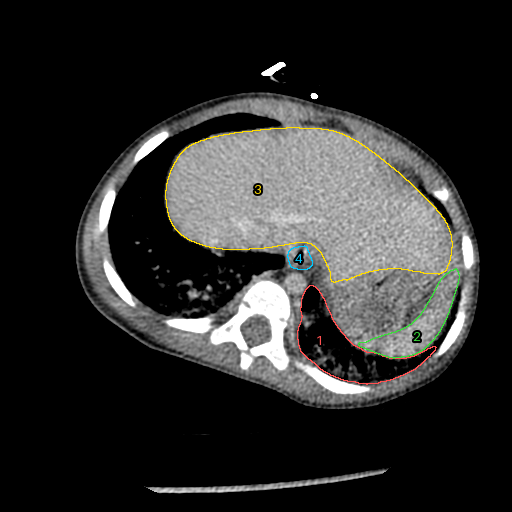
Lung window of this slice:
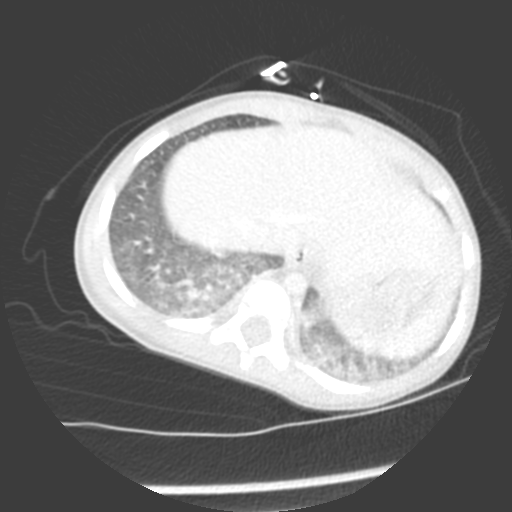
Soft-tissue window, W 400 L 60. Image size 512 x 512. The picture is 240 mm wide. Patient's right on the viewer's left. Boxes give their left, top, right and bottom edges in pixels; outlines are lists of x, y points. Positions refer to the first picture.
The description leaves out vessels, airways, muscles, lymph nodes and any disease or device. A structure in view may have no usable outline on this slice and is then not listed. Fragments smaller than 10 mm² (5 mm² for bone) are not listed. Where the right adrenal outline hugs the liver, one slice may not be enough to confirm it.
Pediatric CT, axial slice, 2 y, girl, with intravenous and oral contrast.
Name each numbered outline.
1: left lung
2: spleen
3: liver
4: esophagus
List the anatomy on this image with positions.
The spinal canal is at outline (254, 315) (263, 316) (267, 320) (270, 328) (269, 339) (258, 344) (248, 343) (242, 332) (242, 326) (244, 323). The right lung is at outline (236, 111) (261, 114) (276, 123) (262, 129) (215, 135) (185, 149) (176, 159) (168, 177) (168, 212) (180, 232) (191, 240) (211, 248) (276, 252) (283, 256) (285, 264) (277, 272) (255, 278) (216, 313) (202, 317) (157, 315) (131, 294) (110, 258) (107, 225) (117, 189) (131, 168) (178, 128); 36.4 cm². The left lung is at outline (309, 285) (319, 290) (340, 330) (363, 350) (390, 358) (413, 356) (432, 346) (436, 347) (435, 350) (415, 369) (378, 383) (358, 383) (330, 375) (308, 359) (298, 345) (301, 298); 11.4 cm². Esophagus at outline (304, 245) (307, 247) (312, 260) (312, 265) (307, 269) (297, 269) (291, 267) (287, 257) (288, 251) (293, 247); 1.1 cm². Liver: outline (286, 127) (321, 128) (342, 133) (398, 171) (447, 223) (452, 247) (446, 270) (438, 274) (388, 268) (333, 282) (321, 253) (310, 243) (222, 249) (191, 241) (174, 228) (166, 207) (166, 183) (174, 162) (186, 147) (213, 136); 67.6 cm². The spleen is at outline (455, 268) (458, 271) (459, 279) (449, 312) (438, 334) (424, 349) (412, 355) (393, 358) (358, 345) (359, 342) (394, 332) (410, 324) (425, 307) (440, 279); 6.7 cm². Bones at left=96, top=190, right=115, bottom=231; outline (106, 261) (112, 267) (128, 291) (133, 302) (132, 305) (123, 300) (109, 282) (104, 270) (104, 263); left=135, top=131, right=167, bottom=160; outline (181, 318) (206, 318) (208, 320) (209, 328) (206, 331) (199, 333) (176, 328) (168, 323) (169, 320); outline (259, 281) (270, 281) (278, 285) (285, 292) (289, 301) (289, 316) (282, 330) (283, 348) (288, 361) (285, 368) (280, 370) (265, 355) (255, 356) (251, 352) (253, 347) (268, 342) (272, 337) (270, 321) (263, 314) (255, 313) (240, 325) (239, 330) (246, 343) (245, 349) (240, 349) (233, 341) (214, 344) (210, 337) (214, 330) (238, 312) (241, 304) (248, 308) (250, 306) (243, 298) (248, 290); left=240, top=353, right=252, bottom=369; outline (314, 368) (336, 380) (349, 384) (363, 386) (366, 389) (364, 391) (357, 393) (336, 393) (325, 388) (308, 373) (310, 370); left=435, top=189, right=448, bottom=200; left=439, top=312, right=464, bottom=353; left=462, top=236, right=473, bottom=267. Skin surface at outline (252, 92) (286, 94) (373, 120) (425, 151) (455, 186) (478, 247) (477, 303) (461, 348) (445, 370) (428, 384) (368, 407) (310, 407) (265, 387) (153, 349) (107, 319) (88, 298) (76, 265) (76, 236) (85, 206) (106, 171) (140, 136) (168, 118) (213, 99).